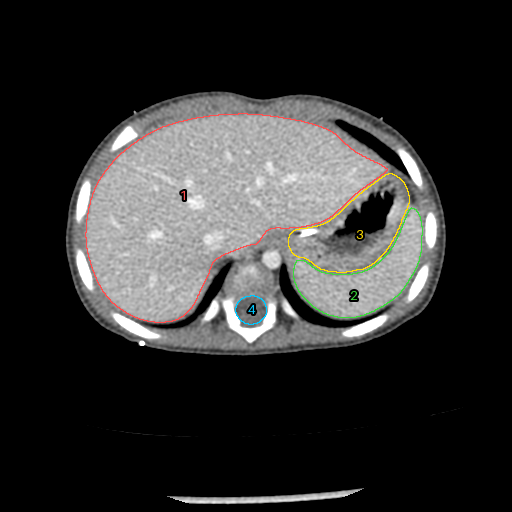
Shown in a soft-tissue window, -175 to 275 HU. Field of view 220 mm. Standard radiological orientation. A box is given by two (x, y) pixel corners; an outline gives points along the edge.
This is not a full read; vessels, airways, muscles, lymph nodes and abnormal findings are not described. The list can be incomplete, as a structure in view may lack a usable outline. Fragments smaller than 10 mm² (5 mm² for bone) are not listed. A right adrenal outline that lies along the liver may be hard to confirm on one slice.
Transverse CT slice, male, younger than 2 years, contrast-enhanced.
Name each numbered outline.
1: liver
2: spleen
3: stomach
4: spinal canal
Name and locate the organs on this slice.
Liver: outline (238, 113) (278, 116) (321, 126) (387, 170) (329, 218) (301, 227) (271, 228) (256, 244) (217, 258) (194, 304) (178, 319) (154, 322) (126, 313) (102, 291) (87, 253) (86, 219) (98, 180) (121, 152) (162, 126) (196, 117)
Right lung: (210, 276)-(221, 294)
Spinal canal: (235, 295)-(266, 324)
Esophagus: (263, 229)-(288, 249)
Left lung: outline (283, 272) (286, 274) (289, 283) (297, 296) (314, 314) (313, 317) (310, 318) (302, 315) (291, 304) (282, 289) (281, 277); outline (362, 138) (377, 142) (393, 155) (398, 165) (392, 163) (383, 157) (375, 149) (366, 143)
Stomach: outline (388, 173) (404, 182) (409, 203) (393, 240) (374, 263) (352, 271) (327, 271) (291, 252) (288, 237) (293, 230) (328, 221) (364, 189)
Spleen: outline (411, 207) (416, 209) (421, 220) (421, 252) (413, 274) (392, 300) (364, 315) (337, 317) (319, 311) (300, 294) (293, 278) (296, 260) (304, 260) (322, 272) (333, 274) (366, 270) (389, 251)
Bones: (76, 181)-(90, 221); (76, 250)-(92, 289); (112, 126)-(137, 150); (112, 313)-(159, 338); (204, 300)-(218, 320); outline (230, 298) (232, 299) (233, 303) (233, 310) (239, 319) (239, 325) (246, 328) (254, 328) (260, 326) (263, 323) (263, 320) (268, 311) (268, 304) (272, 302) (275, 306) (275, 320) (272, 326) (249, 342) (242, 335) (229, 326) (226, 311) (223, 306) (223, 301); (283, 301)-(295, 316); (343, 315)-(386, 336); (398, 149)-(421, 186); (408, 265)-(428, 301); (425, 212)-(436, 247)
Skin surface: outline (196, 92) (231, 92) (259, 98) (292, 94) (321, 96) (360, 110) (396, 132) (427, 169) (443, 211) (443, 263) (427, 304) (398, 327) (366, 341) (265, 355) (168, 351) (127, 339) (99, 323) (84, 306) (76, 290) (66, 253) (68, 209) (78, 177) (96, 147) (123, 120) (163, 100)